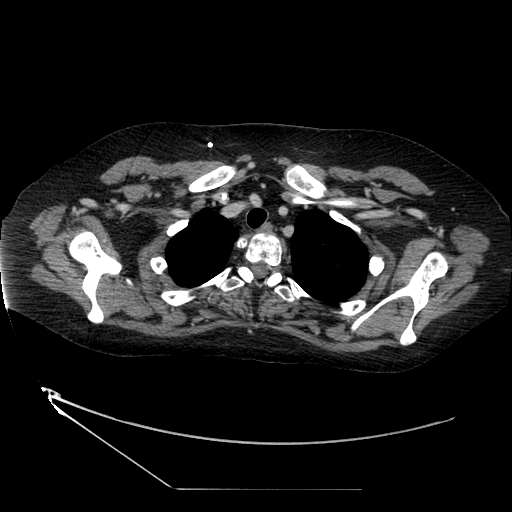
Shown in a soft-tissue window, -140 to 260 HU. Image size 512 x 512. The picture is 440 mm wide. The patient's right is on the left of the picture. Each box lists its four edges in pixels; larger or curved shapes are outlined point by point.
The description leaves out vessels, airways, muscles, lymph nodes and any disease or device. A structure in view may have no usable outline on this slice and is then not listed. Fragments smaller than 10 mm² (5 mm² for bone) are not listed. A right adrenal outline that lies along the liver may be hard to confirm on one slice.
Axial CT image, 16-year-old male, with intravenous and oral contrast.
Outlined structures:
Right lung at outline (202, 212) (213, 212) (222, 216) (236, 230) (237, 236) (223, 268) (218, 273) (198, 285) (190, 287) (180, 285) (170, 273) (166, 260) (166, 248) (170, 241). Spinal canal at left=253, top=261, right=269, bottom=281. Esophagus at left=258, top=223, right=270, bottom=232. Left lung: outline (308, 210) (322, 212) (338, 224) (346, 226) (367, 252) (367, 270) (363, 284) (344, 299) (317, 299) (294, 278) (290, 244) (298, 217). The bones are at outline (85, 231) (91, 232) (96, 237) (100, 247) (121, 266) (121, 269) (116, 274) (111, 275) (105, 273) (100, 276) (96, 288) (96, 300) (104, 313) (103, 320) (100, 322) (94, 322) (88, 318) (92, 302) (81, 288) (81, 282) (88, 271) (83, 263) (71, 255) (69, 250) (70, 242) (79, 239); left=150, top=256, right=166, bottom=274; left=161, top=289, right=193, bottom=306; outline (183, 219) (186, 219) (188, 221) (187, 225) (169, 236) (166, 232) (168, 227) (177, 221); outline (222, 165) (230, 166) (235, 171) (233, 176) (224, 184) (200, 192) (193, 192) (189, 189) (189, 185) (194, 180) (201, 175); outline (242, 266) (245, 266) (250, 270) (253, 274) (253, 278) (249, 282) (245, 281) (243, 285) (240, 287) (235, 287) (233, 289) (224, 291) (215, 284) (203, 287) (202, 286) (203, 284) (220, 274) (227, 268) (230, 269) (227, 275) (228, 278) (234, 276) (241, 280) (242, 278) (238, 273) (238, 268); left=237, top=238, right=247, bottom=247; left=245, top=233, right=281, bottom=265; left=265, top=272, right=282, bottom=286; outline (288, 278) (295, 282) (307, 294) (307, 296) (300, 296) (292, 301) (288, 301) (276, 293) (274, 289) (277, 286) (287, 286) (288, 288) (290, 286); left=286, top=165, right=325, bottom=198; outline (332, 210) (337, 212) (342, 220) (350, 222) (353, 225) (357, 226) (360, 230) (358, 232) (348, 225) (334, 219) (329, 214); left=341, top=299, right=365, bottom=316; outline (432, 252) (439, 253) (445, 259) (447, 269) (441, 277) (436, 278) (430, 284) (428, 302) (413, 317) (412, 329) (416, 337) (414, 341) (402, 344) (399, 339) (408, 325) (414, 309) (413, 300) (408, 295) (392, 299) (381, 305) (368, 319) (364, 320) (354, 330) (352, 329) (352, 325) (357, 318) (388, 296) (405, 287) (410, 281) (409, 278) (427, 255); left=369, top=256, right=384, bottom=275. Skin surface at outline (149, 122) (265, 122) (313, 128) (359, 128) (388, 132) (425, 146) (480, 182) (508, 217) (511, 272) (505, 304) (428, 361) (395, 373) (368, 373) (309, 363) (268, 363) (205, 355) (120, 357) (77, 345) (9, 310) (1, 296) (1, 223) (19, 194) (51, 167) (98, 139) (122, 128).